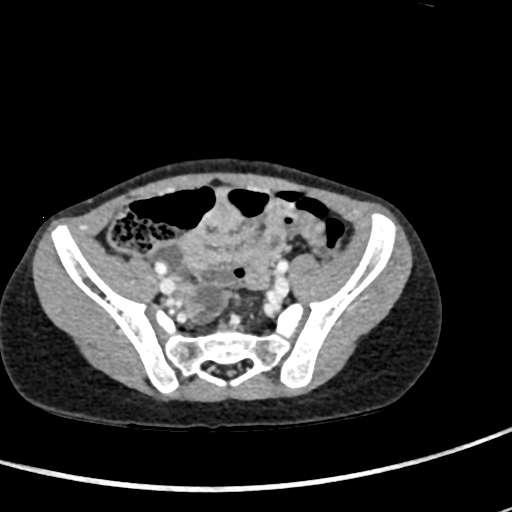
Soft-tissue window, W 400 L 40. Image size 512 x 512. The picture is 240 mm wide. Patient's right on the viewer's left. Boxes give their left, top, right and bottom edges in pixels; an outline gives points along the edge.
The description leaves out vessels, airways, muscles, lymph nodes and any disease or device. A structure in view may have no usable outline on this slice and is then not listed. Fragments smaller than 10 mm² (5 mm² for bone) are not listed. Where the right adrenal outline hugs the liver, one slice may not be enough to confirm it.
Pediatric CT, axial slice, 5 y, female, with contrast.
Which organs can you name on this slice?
Large intestine and small intestine.
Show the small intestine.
Outline (232, 186) (300, 190) (321, 201) (330, 212) (326, 217) (312, 221) (284, 214) (281, 223) (285, 240) (282, 249) (270, 259) (267, 286) (260, 290) (239, 287) (218, 317) (207, 324) (196, 325) (186, 314) (185, 293) (166, 263) (152, 261) (151, 258) (175, 244) (183, 234) (195, 230) (217, 207) (217, 189) with a hole (243, 219) (247, 222) (245, 229) (230, 236) (228, 233) with a hole (241, 241) (244, 244) (231, 252) (216, 252) (203, 247) (204, 244) (228, 245).
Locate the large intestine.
Outline (202, 185) (210, 186) (215, 191) (215, 206) (203, 216) (196, 227) (180, 234) (170, 245) (151, 255) (138, 256) (118, 251) (108, 244) (110, 225) (128, 201); left=234, top=296, right=259, bottom=306; left=284, top=216, right=346, bottom=258.
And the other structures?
Skeleton: outline (375, 214) (386, 217) (395, 228) (389, 257) (379, 273) (337, 317) (318, 350) (310, 379) (300, 387) (290, 387) (282, 381) (281, 365) (268, 367) (234, 384) (234, 380) (254, 365) (248, 357) (230, 363) (206, 359) (199, 365) (201, 371) (222, 381) (220, 385) (197, 373) (185, 374) (166, 357) (177, 385) (171, 391) (161, 391) (150, 379) (137, 350) (118, 323) (69, 275) (52, 238) (56, 228) (67, 228) (97, 276) (118, 295) (144, 306) (144, 314) (162, 349) (171, 334) (158, 322) (160, 311) (171, 320) (173, 332) (178, 336) (198, 338) (235, 332) (261, 340) (277, 332) (278, 319) (283, 311) (294, 304) (299, 305) (301, 315) (285, 339) (289, 348) (281, 356) (284, 362) (310, 315) (312, 303) (336, 294) (358, 267) (368, 245)
Outer skin contour: outline (211, 157) (258, 159) (315, 174) (374, 194) (393, 205) (408, 220) (435, 274) (441, 300) (441, 326) (428, 365) (398, 400) (367, 415) (299, 427) (247, 426) (161, 431) (62, 417) (32, 405) (17, 391) (1, 370) (1, 287) (39, 228) (59, 211) (142, 172) (171, 162)